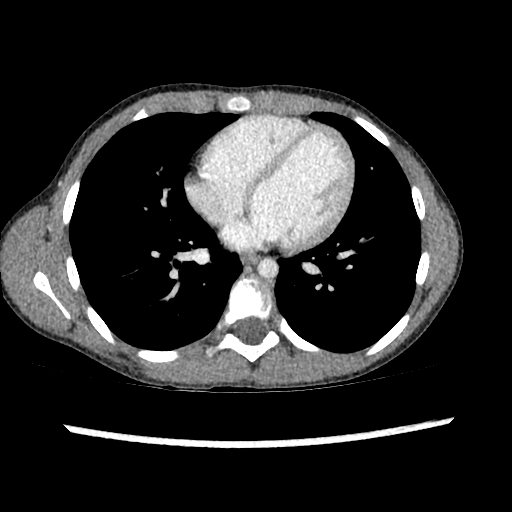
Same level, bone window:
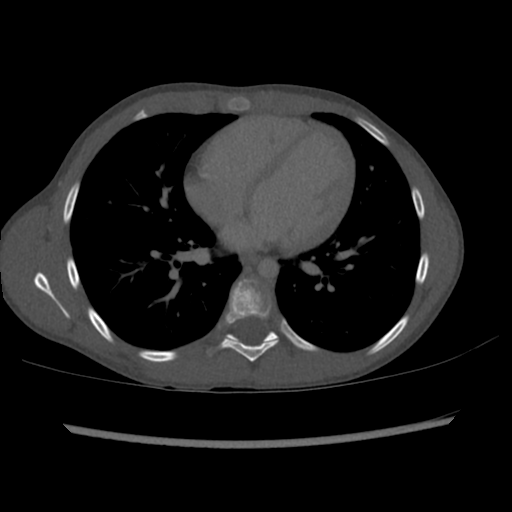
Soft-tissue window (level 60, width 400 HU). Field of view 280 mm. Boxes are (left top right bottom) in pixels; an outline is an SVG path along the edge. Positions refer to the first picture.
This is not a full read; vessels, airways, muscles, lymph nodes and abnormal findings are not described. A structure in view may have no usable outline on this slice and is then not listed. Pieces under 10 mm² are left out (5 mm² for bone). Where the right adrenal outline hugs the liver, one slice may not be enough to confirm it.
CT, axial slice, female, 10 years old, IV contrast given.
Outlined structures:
| Structure | Location |
|---|---|
| Spinal canal | (235 316 269 343) |
| Right lung | outline M169 112H212L235 117L212 133L191 154L183 170L185 199L215 235V244L212 247H194V241L189 239L188 249L170 253L167 276L175 282L163 297L153 302H165L167 307L176 296L182 284L176 262L205 266L213 263V255L221 258L235 254L241 270L229 286L221 314L204 335L170 349H149L119 337L90 302L72 254L70 222L82 177L104 145L123 128Z with a hole M164 186L172 187L166 208L159 204Z with a hole M151 249L160 251L162 259L154 260L149 255Z with a hole M144 262V268L137 271L131 281L129 276L119 278Z |
| Left lung | outline M317 112H330L354 122L391 153L407 181L419 221V258L411 300L403 314L376 341L354 351H333L305 339L290 326L276 299L280 262L323 244L340 225L354 193L356 158L352 148L339 129L313 117Z with a hole M363 235L375 237L360 246L356 256L344 260L333 258L338 251L354 247Z with a hole M312 255L324 274L321 279L306 274L299 267L300 259H308Z |
| Heart | outline M249 113L320 122L334 129L346 141L354 161L349 201L333 230L315 245L292 253L267 248L236 251L218 236L189 201L185 179L200 148L218 132Z |
| Esophagus | (240 252 259 266) |
| Bones | outline M38 272H41L47 278L53 294L67 311L69 317H66L64 315L58 305L46 293L35 286L33 279Z; outline M76 182L78 183L77 194L75 197V201L73 204L69 220L65 223L63 220L64 202L70 188Z; (66 258 79 289); outline M88 308H91L106 325L113 339L112 342L108 341L103 337L93 326L88 317Z; (134 110 146 119); (139 350 177 362); outline M269 332H274L277 335V343L267 349L253 361H250L246 357L231 348L219 347L220 343L227 334L233 335L246 345L255 346L259 345Z; outline M243 279L254 280L256 282L255 283L252 281L250 285L260 292L263 301V307L265 309L269 305V312L265 317L248 315L239 318L232 323H227L225 318L226 314L230 309V297L232 290L237 283Z; (228 97 249 109); outline M282 320H284L287 325L300 338L317 349L315 351H309L297 347L281 331L280 324Z; outline M357 118H362L375 126L386 137L388 144L381 142L373 136L356 120Z; outline M405 316H408V320L405 327L400 333L380 350L375 353H369L368 352L370 349Z; (412 187 425 218); (416 253 429 283) |
| Skin surface | outline M180 83L222 86L285 84L332 92L365 108L420 156L455 211L463 251L459 274L446 301L428 327L405 350L365 375L321 387L281 391L240 388L188 391L149 386L116 373L38 333L13 311L1 295V226L48 184L77 139L107 110L142 90Z |